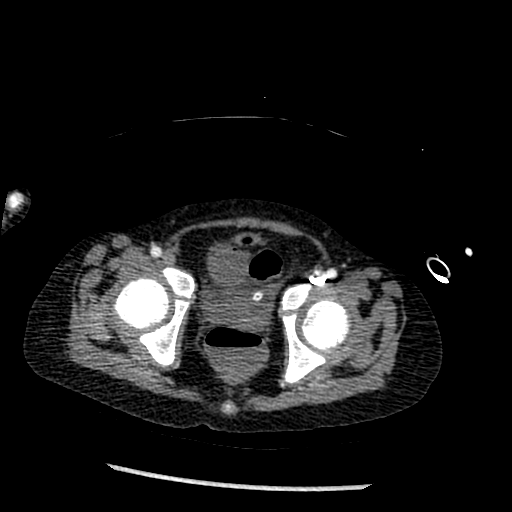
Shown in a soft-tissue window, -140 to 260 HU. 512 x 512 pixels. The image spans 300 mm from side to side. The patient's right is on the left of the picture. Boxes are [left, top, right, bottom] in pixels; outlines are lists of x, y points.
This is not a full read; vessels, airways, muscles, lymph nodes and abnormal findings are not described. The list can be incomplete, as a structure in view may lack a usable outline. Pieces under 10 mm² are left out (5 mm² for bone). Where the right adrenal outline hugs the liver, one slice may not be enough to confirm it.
CT, axial slice, 6 y, girl, IV and oral contrast given.
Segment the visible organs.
- Right femoral head: outline 139,278 148,278 157,282 164,289 168,299 168,307 164,316 158,322 143,327 136,327 129,324 118,314 115,308 115,303 121,290 129,282; 7.0 cm²
- Large intestine: outline 243,232 257,232 266,239 265,243 258,243 248,249 251,253 250,258 264,247 272,248 282,255 285,263 281,275 259,281 248,274 246,262 247,279 259,287 241,297 224,302 205,299 201,294 209,280 207,267 209,248 219,240; 13.4 cm²
- Urinary bladder: outline 261,289 270,290 275,295 275,303 270,311 258,319 232,324 219,324 209,322 202,314 203,303 213,305 227,304 241,300; 5.7 cm²
- Rectum: outline 216,326 258,332 264,337 269,349 269,359 265,365 250,378 234,386 225,383 218,375 203,347 205,333; 10.2 cm²
- Left femoral head: outline 323,301 330,301 338,304 346,311 349,318 347,334 337,345 331,348 321,348 314,345 305,336 302,328 304,319 310,308 316,303; 6.0 cm²
- Other bones: outline 176,300 188,302 188,306 183,314 178,328 174,347 174,359 170,364 164,365 157,362 152,357 147,348 140,341 140,337 146,333 155,331 158,328 166,325 172,319 175,311; outline 166,268 173,268 179,270 192,278 194,288 190,297 178,295 173,290 172,286 168,282 163,272 163,270; outline 303,284 308,284 310,286 304,301 294,309 283,309 282,300 285,292 290,288; outline 293,314 295,314 296,316 294,327 298,339 309,349 322,356 325,361 309,371 297,381 289,382 286,381 285,378 289,359 289,344 283,317
- Skin surface: outline 228,198 268,200 304,210 320,218 371,257 400,272 417,287 427,301 439,330 441,363 431,385 416,402 378,419 306,431 227,433 203,426 173,429 137,419 65,389 41,377 29,365 24,354 28,314 52,271 69,250 100,232 136,226 188,204